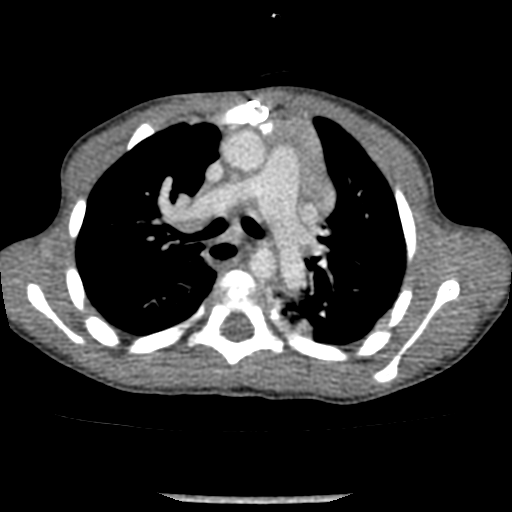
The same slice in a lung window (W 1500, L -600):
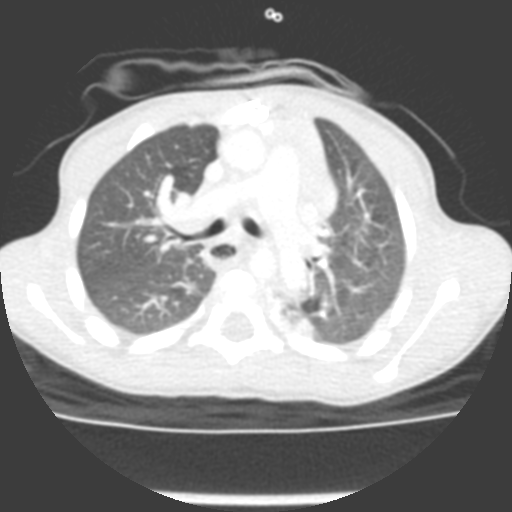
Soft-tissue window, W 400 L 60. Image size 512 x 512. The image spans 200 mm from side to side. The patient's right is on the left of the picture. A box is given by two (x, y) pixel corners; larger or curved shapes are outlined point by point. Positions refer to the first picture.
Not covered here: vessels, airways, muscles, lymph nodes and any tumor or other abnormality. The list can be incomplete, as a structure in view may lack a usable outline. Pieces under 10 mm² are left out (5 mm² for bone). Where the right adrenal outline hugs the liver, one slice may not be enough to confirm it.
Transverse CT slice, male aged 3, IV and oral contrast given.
Outlined structures:
[{"structure": "right lung", "location": ["outline (178, 124) (214, 126) (219, 134) (217, 156) (207, 165) (201, 184) (191, 195) (180, 191) (172, 197) (174, 179) (167, 175) (157, 193) (158, 215) (136, 222) (162, 229) (159, 247) (162, 252) (171, 247) (182, 249) (200, 245) (198, 254) (215, 277) (209, 291) (187, 317) (156, 331) (133, 333) (109, 321) (92, 303) (78, 268) (76, 246) (88, 199) (101, 177) (142, 141)"], "area": "29.1 cm²"},
{"structure": "esophagus", "location": ["(204, 238)-(241, 266)"], "area": "1.4 cm²"},
{"structure": "spinal canal", "location": ["(222, 313)-(251, 340)"]},
{"structure": "thymus", "location": ["outline (298, 116) (307, 118) (311, 122) (319, 142) (326, 173) (333, 186) (333, 204) (326, 213) (317, 205) (308, 190) (302, 161) (297, 150) (279, 138) (276, 133) (277, 124) (280, 121)"], "area": "3.8 cm²"},
{"structure": "left lung", "location": ["outline (320, 118) (332, 122) (347, 134) (381, 175) (395, 203) (403, 238) (403, 272) (393, 299) (361, 336) (342, 343) (322, 339) (300, 308) (305, 300) (317, 294) (316, 275) (319, 271) (325, 274) (330, 293) (322, 294) (321, 307) (314, 315) (327, 320) (329, 309) (338, 307) (334, 297) (336, 280) (329, 265) (333, 252) (330, 243) (336, 235) (329, 219) (338, 204) (338, 188) (328, 168) (316, 126)"], "area": "19.3 cm²"},
{"structure": "bones", "location": ["outline (29, 284) (35, 284) (39, 287) (44, 299) (51, 310) (70, 331) (79, 336) (83, 340) (82, 343) (77, 343) (72, 340) (51, 318) (37, 309) (32, 304) (28, 299) (27, 294) (27, 287)", "(66, 268)-(84, 309)", "(69, 200)-(85, 236)", "(86, 316)-(117, 345)", "(128, 124)-(153, 148)", "outline (200, 308) (202, 308) (203, 311) (194, 323) (187, 327) (172, 343) (145, 353) (136, 353) (130, 350) (138, 339) (183, 324) (196, 314)", "outline (232, 270) (240, 270) (252, 278) (255, 285) (247, 297) (260, 308) (267, 329) (281, 341) (281, 351) (276, 352) (269, 348) (259, 349) (232, 364) (210, 345) (202, 343) (190, 345) (191, 338) (207, 324) (212, 309) (216, 305) (224, 303) (228, 289) (223, 288) (220, 282) with a hole (232, 309) (242, 310) (250, 319) (255, 329) (254, 335) (250, 339) (236, 343) (219, 334) (220, 324)", "(222, 103)-(248, 124)", "outline (273, 313) (275, 313) (279, 317) (285, 329) (291, 334) (297, 334) (315, 343) (336, 348) (345, 355) (345, 358) (342, 360) (324, 360) (302, 353) (292, 346) (284, 337) (281, 337) (279, 335) (272, 318)", "(358, 331)-(389, 355)", "outline (451, 279) (455, 280) (459, 286) (459, 292) (457, 296) (454, 299) (451, 299) (443, 303) (434, 312) (421, 333) (399, 355) (395, 376) (387, 381) (378, 381) (374, 377) (375, 374) (384, 369) (401, 351) (405, 344) (421, 325) (432, 308) (440, 286) (445, 281)", "(389, 290)-(411, 326)", "outline (397, 190) (400, 191) (409, 207) (415, 228) (415, 249) (410, 258) (400, 218) (398, 204) (396, 200)"]},
{"structure": "skin surface", "location": ["outline (270, 83) (323, 89) (380, 115) (420, 151) (431, 173) (438, 201) (452, 218) (487, 230) (510, 243) (510, 304) (480, 341) (459, 361) (424, 381) (370, 401) (333, 404) (124, 391) (62, 365) (23, 339) (1, 309) (4, 304) (0, 282) (1, 246) (37, 232) (51, 219) (59, 201) (64, 160) (76, 141) (105, 120) (151, 99)"]}]